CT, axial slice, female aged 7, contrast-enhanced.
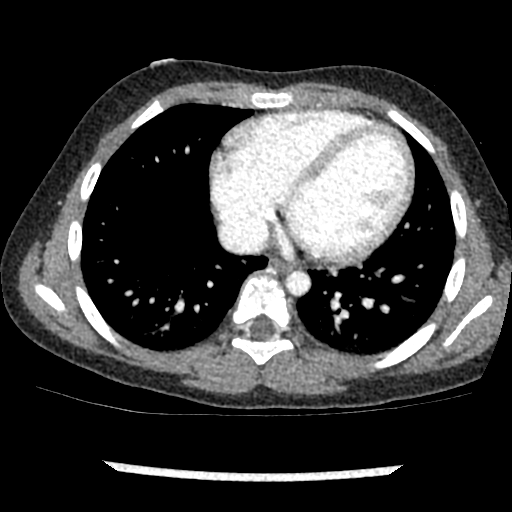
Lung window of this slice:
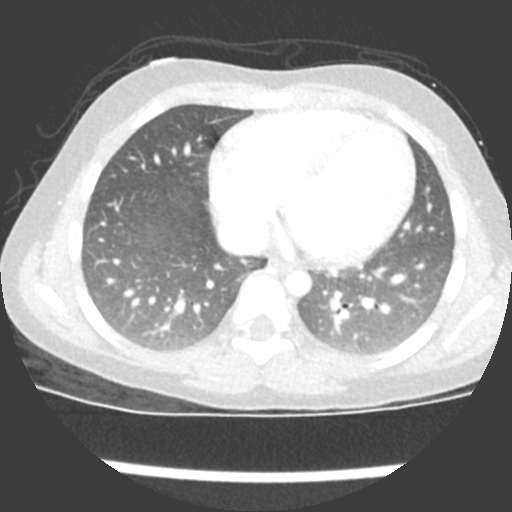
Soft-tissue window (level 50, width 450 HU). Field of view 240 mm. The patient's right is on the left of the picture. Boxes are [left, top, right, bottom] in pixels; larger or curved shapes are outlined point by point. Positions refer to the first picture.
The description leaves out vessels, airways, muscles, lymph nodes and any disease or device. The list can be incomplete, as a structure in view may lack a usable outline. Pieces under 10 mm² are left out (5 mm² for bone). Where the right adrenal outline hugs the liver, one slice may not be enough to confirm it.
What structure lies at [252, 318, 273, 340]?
Vertebral canal.
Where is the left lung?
Outline 410,137 427,153 437,170 447,195 453,225 451,262 433,308 427,312 419,305 420,299 403,293 396,295 402,302 416,308 416,312 405,311 404,308 396,310 388,301 378,300 372,294 359,293 356,300 349,301 342,290 325,288 321,291 325,303 319,306 324,311 323,317 317,321 317,331 312,332 300,315 298,303 311,291 317,276 335,279 355,272 361,281 382,280 388,268 380,265 366,272 366,263 398,229 401,230 400,238 410,229 410,220 405,220 405,216 414,201 416,188 416,161 408,142 with a hole 398,271 405,272 408,278 402,284 391,286 387,280.
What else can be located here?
- Right lung: outline 186,103 251,110 248,117 222,136 210,156 208,207 217,240 223,249 239,256 262,256 267,263 247,275 235,301 209,335 183,347 153,349 115,330 92,300 81,268 82,228 96,182 111,156 143,124 173,106
- Heart: outline 296,109 346,111 381,120 402,136 411,155 413,188 406,209 378,246 351,263 331,267 297,266 279,254 236,252 225,248 220,241 210,196 210,163 219,142 228,131 248,118 265,112
- Esophagus: [269, 255, 290, 275]
- Bone: [36, 285, 63, 310]; [68, 222, 81, 258]; outline 78,288 83,290 89,297 108,327 113,336 114,341 112,342 101,335 87,319 78,301 76,294 76,290; [80, 164, 99, 198]; [134, 102, 161, 126]; outline 276,337 289,341 291,343 291,347 289,349 279,351 263,363 257,363 249,354 234,346 232,343 236,338 253,342 266,342; [234, 277, 288, 327]; [252, 92, 291, 107]; outline 429,325 432,325 434,327 433,331 426,342 416,351 394,364 384,367 379,367 377,365 389,353 411,336 422,328; outline 391,111 397,112 414,125 427,138 432,147 431,150 427,149 422,145 410,133 396,122 389,114; [445, 260, 465, 299]; outline 487,296 491,298 490,305 482,313 471,319 461,329 455,338 449,344 446,344 446,339 472,308 479,301; [450, 192, 466, 235]
- Body surface (skin): outline 166,59 201,60 272,71 344,65 377,67 419,83 454,113 475,144 510,211 510,304 491,353 473,380 448,391 366,407 215,408 98,375 44,349 17,326 1,301 1,246 68,138 96,100 126,76